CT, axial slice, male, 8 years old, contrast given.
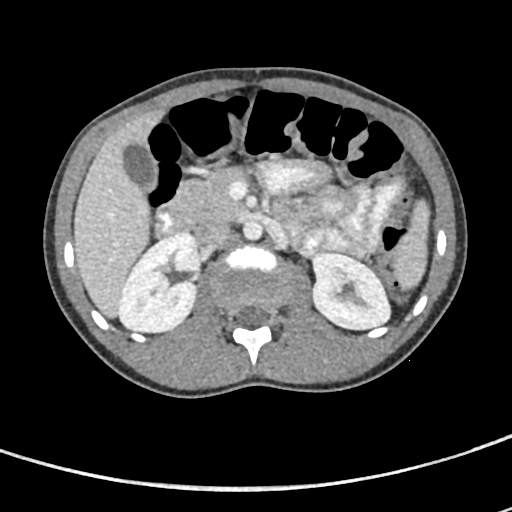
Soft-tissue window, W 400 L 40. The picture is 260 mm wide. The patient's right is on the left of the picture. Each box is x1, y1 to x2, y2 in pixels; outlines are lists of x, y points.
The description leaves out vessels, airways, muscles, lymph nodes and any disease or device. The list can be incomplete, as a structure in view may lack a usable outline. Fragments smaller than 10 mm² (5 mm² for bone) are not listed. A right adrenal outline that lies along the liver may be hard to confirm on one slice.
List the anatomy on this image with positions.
| Structure | Location |
|---|---|
| Vertebral canal | x1=236 y1=306 x2=265 y2=327 |
| Liver | outline [158, 109, 164, 113, 150, 129, 146, 140, 129, 142, 120, 154, 126, 178, 145, 198, 148, 235, 121, 286, 116, 313, 111, 318, 97, 306, 80, 273, 74, 237, 76, 207, 90, 167, 105, 143, 129, 122] |
| Gallbladder | x1=122 y1=143 x2=156 y2=192 |
| Spleen | x1=393 y1=198 x2=430 y2=289 |
| Stomach | x1=294 y1=142 x2=305 y2=152 |
| Pancreas | outline [222, 167, 239, 167, 245, 171, 245, 181, 235, 180, 226, 186, 228, 196, 245, 206, 246, 211, 242, 215, 228, 222, 197, 222, 186, 211, 172, 205, 171, 201, 183, 182, 201, 181, 215, 169] |
| Duodenum | x1=154 y1=205 x2=191 y2=239; x1=271 y1=199 x2=289 y2=221 |
| Small bowel | outline [282, 159, 324, 162, 332, 169, 329, 183, 344, 189, 347, 186, 340, 176, 373, 182, 403, 174, 406, 186, 396, 194, 385, 213, 379, 228, 377, 250, 362, 259, 334, 250, 318, 251, 310, 258, 302, 256, 281, 226, 290, 217, 291, 209, 281, 198, 265, 193, 255, 183, 250, 170, 252, 164, 259, 160] |
| Large bowel | outline [260, 90, 314, 96, 366, 112, 390, 127, 400, 139, 406, 152, 404, 170, 396, 175, 360, 180, 352, 176, 342, 163, 309, 152, 301, 140, 295, 141, 289, 151, 260, 157, 237, 150, 208, 160, 184, 155, 181, 159, 183, 176, 173, 197, 154, 208, 150, 207, 147, 196, 158, 184, 158, 169, 148, 147, 148, 138, 170, 109, 199, 97, 221, 101, 235, 95, 249, 97]; outline [410, 187, 415, 188, 415, 193, 408, 215, 408, 229, 394, 250, 391, 258, 391, 269, 395, 279, 408, 296, 406, 305, 397, 306, 389, 298, 384, 284, 373, 268, 372, 257, 379, 249, 382, 225, 390, 208, 398, 195] |
| Right kidney | outline [180, 232, 188, 233, 194, 238, 199, 269, 182, 271, 167, 264, 161, 269, 161, 276, 171, 285, 180, 282, 193, 284, 195, 297, 189, 313, 167, 331, 141, 332, 128, 328, 122, 323, 118, 309, 122, 289, 129, 275, 151, 247] |
| Left kidney | outline [323, 252, 349, 256, 375, 274, 390, 305, 391, 315, 385, 323, 370, 329, 349, 329, 333, 323, 317, 309, 312, 293, 317, 280, 312, 258] |
| Bone | x1=64 y1=242 x2=73 y2=266; x1=92 y1=311 x2=108 y2=329; x1=135 y1=336 x2=142 y2=339; x1=226 y1=247 x2=275 y2=270; outline [264, 326, 267, 326, 269, 328, 271, 338, 269, 341, 260, 346, 257, 351, 255, 362, 253, 363, 247, 348, 243, 344, 237, 342, 234, 339, 233, 332, 236, 328, 242, 328, 252, 331]; x1=368 y1=327 x2=386 y2=337; x1=413 y1=296 x2=426 y2=314; x1=437 y1=230 x2=445 y2=254 |
| Body surface (skin) | outline [232, 67, 307, 68, 351, 80, 398, 103, 422, 120, 438, 140, 453, 169, 467, 227, 465, 266, 457, 291, 422, 342, 399, 364, 366, 383, 328, 392, 248, 387, 197, 398, 164, 395, 133, 383, 102, 361, 77, 334, 54, 297, 44, 261, 44, 216, 56, 172, 79, 132, 107, 109, 165, 80, 198, 70] |